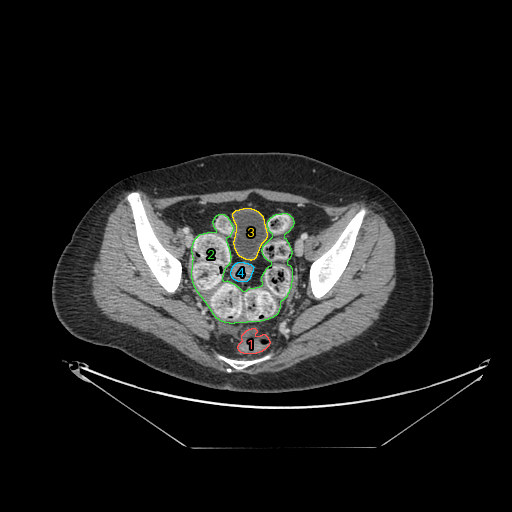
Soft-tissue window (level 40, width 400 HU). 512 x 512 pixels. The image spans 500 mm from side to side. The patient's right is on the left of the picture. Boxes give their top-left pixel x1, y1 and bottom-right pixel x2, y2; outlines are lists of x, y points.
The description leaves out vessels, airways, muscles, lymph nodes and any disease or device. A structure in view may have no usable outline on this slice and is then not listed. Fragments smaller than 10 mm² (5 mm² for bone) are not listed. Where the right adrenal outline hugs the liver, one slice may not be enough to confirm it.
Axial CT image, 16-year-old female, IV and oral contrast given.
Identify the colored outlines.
1: rectum
2: large intestine
3: urinary bladder
4: uterus and cervix
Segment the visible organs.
[{"structure": "large intestine", "location": ["outline [281, 213, 289, 214, 294, 223, 284, 235, 292, 251, 287, 261, 292, 268, 291, 287, 280, 302, 278, 313, 260, 321, 229, 323, 219, 320, 192, 282, 191, 247, 194, 239, 199, 234, 216, 231, 212, 223, 216, 215, 228, 217, 233, 226, 226, 238, 231, 257, 222, 279, 245, 291, 262, 284, 261, 276, 271, 264, 261, 251, 272, 236, 267, 221]"]},
{"structure": "urinary bladder", "location": ["x1=232 y1=208 x2=267 y2=260"]},
{"structure": "rectum", "location": ["x1=237 y1=328 x2=270 y2=353"]},
{"structure": "uterus and cervix", "location": ["x1=230 y1=262 x2=254 y2=281"]},
{"structure": "bones", "location": ["outline [132, 193, 137, 193, 139, 195, 138, 200, 142, 203, 146, 217, 158, 241, 181, 264, 180, 281, 172, 292, 166, 290, 156, 279, 139, 248, 132, 207, 128, 200, 128, 196]", "outline [220, 356, 230, 360, 238, 361, 259, 360, 266, 356, 268, 357, 266, 359, 263, 359, 238, 369, 223, 360]", "x1=227 y1=368 x2=230 y2=371", "outline [362, 211, 362, 221, 345, 269, 330, 289, 321, 297, 317, 298, 311, 289, 311, 265, 337, 241, 351, 220]"]},
{"structure": "skin surface", "location": ["outline [234, 152, 282, 152, 307, 156, 374, 184, 394, 200, 421, 239, 433, 279, 429, 325, 412, 350, 353, 379, 302, 391, 255, 395, 205, 387, 168, 375, 118, 349, 79, 339, 59, 321, 52, 304, 56, 264, 80, 220, 104, 192, 120, 180, 140, 172, 212, 154]"]}]